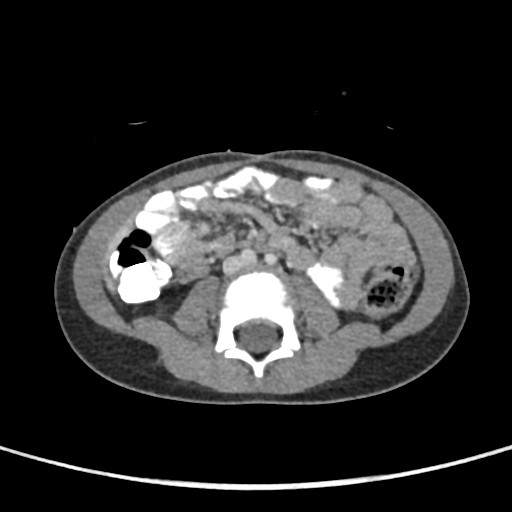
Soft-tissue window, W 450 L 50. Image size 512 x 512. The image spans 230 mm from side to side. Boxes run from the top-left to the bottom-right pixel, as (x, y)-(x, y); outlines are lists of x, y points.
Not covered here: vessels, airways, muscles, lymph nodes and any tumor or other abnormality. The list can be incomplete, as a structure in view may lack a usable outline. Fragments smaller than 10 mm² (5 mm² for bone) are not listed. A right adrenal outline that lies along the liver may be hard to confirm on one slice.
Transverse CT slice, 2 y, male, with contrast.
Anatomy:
[{"structure": "liver", "location": ["outline (134, 210) (135, 212) (129, 225) (111, 250) (107, 260) (107, 272) (113, 283) (112, 292) (110, 291) (106, 283) (102, 271) (103, 257) (112, 237)"], "area": "1.1 cm²"},
{"structure": "small intestine", "location": ["outline (249, 165) (294, 180) (319, 176) (357, 183) (391, 207) (393, 219) (408, 233) (416, 260) (376, 263) (363, 278) (359, 309) (340, 310) (333, 307) (316, 285) (286, 259) (281, 249) (263, 249) (269, 235) (255, 219) (238, 213) (208, 216) (199, 212) (192, 218) (205, 220) (211, 225) (211, 231) (203, 238) (205, 240) (232, 231) (235, 247) (230, 254) (214, 261) (205, 276) (185, 284) (178, 283) (169, 262) (158, 250) (153, 232) (136, 222) (137, 212) (158, 192) (180, 190) (205, 180) (219, 180)"], "area": "43.0 cm²"},
{"structure": "large intestine", "location": ["outline (134, 223) (152, 234) (155, 249) (169, 266) (172, 282) (163, 287) (155, 299) (127, 303) (118, 293) (109, 270) (109, 261) (114, 249)", "outline (382, 263) (417, 263) (419, 265) (419, 274) (404, 307) (387, 317) (371, 318) (362, 312) (361, 299) (372, 273)"], "area": "11.9 cm²"},
{"structure": "bones", "location": ["outline (254, 272) (271, 273) (282, 284) (285, 292) (283, 305) (291, 308) (299, 343) (298, 349) (293, 350) (291, 356) (267, 362) (260, 377) (256, 376) (253, 367) (246, 361) (226, 357) (224, 350) (218, 352) (215, 349) (220, 331) (220, 313) (226, 307) (225, 296) (230, 284) (240, 276) with a hole (258, 317) (279, 324) (284, 333) (281, 346) (261, 362) (254, 361) (246, 352) (238, 349) (232, 335) (235, 325)"]},
{"structure": "skin surface", "location": ["outline (282, 150) (330, 152) (374, 168) (407, 186) (436, 212) (455, 243) (468, 287) (464, 323) (444, 356) (417, 378) (391, 391) (317, 405) (177, 401) (127, 389) (90, 368) (64, 335) (54, 295) (60, 256) (79, 223) (121, 189) (173, 162) (211, 152)"]}]